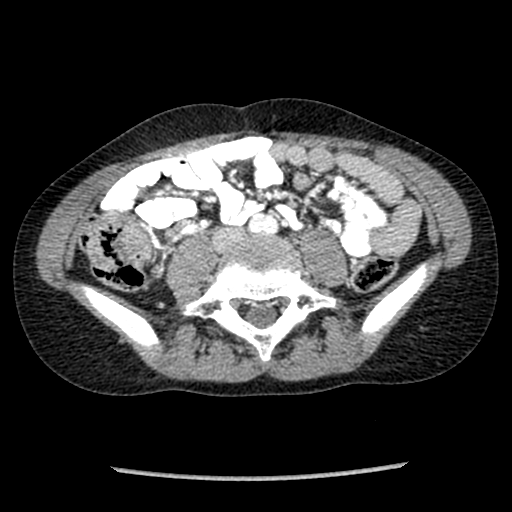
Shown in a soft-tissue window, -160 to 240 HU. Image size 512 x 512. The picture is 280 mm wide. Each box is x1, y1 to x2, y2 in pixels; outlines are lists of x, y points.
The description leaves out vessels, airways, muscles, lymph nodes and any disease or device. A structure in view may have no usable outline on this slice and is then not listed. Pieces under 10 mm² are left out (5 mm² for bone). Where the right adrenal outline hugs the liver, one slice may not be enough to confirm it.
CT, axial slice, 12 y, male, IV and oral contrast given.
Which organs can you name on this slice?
Large intestine and small intestine.
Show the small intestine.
Outline [252, 136, 272, 142, 292, 142, 302, 146, 306, 152, 318, 147, 328, 152, 359, 154, 373, 160, 397, 177, 404, 195, 420, 206, 416, 238, 399, 255, 379, 255, 373, 251, 354, 255, 347, 252, 338, 235, 321, 222, 322, 218, 336, 219, 341, 224, 344, 222, 342, 209, 327, 196, 334, 178, 343, 173, 336, 165, 321, 173, 308, 164, 298, 166, 279, 161, 277, 163, 284, 172, 283, 182, 257, 188, 254, 159, 230, 161, 221, 169, 223, 179, 248, 200, 258, 200, 265, 206, 243, 224, 221, 222, 219, 201, 212, 188, 181, 188, 167, 174, 161, 175, 154, 184, 143, 187, 130, 209, 102, 209, 99, 206, 110, 187, 138, 166]; outline [159, 197, 191, 199, 196, 203, 196, 214, 192, 217, 179, 219, 164, 228, 158, 228, 140, 218, 138, 223, 145, 232, 151, 247, 149, 249, 130, 247, 124, 240, 124, 230, 130, 214, 141, 203]; outline [277, 204, 283, 204, 294, 210, 297, 215, 297, 219, 300, 222, 303, 222, 304, 226, 300, 229, 291, 229, 287, 218, 274, 207]; x1=293 y1=172 x2=311 y2=189.
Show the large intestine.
Outline [107, 210, 121, 210, 125, 213, 123, 243, 129, 249, 145, 251, 149, 256, 149, 260, 142, 268, 145, 274, 145, 284, 140, 289, 134, 291, 116, 289, 100, 281, 94, 275, 88, 257, 79, 245, 79, 231, 86, 218, 91, 214]; x1=350 y1=256 x2=398 y2=293.
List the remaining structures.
Skeleton: outline [85, 287, 91, 288, 143, 318, 155, 334, 157, 342, 147, 346, 130, 337, 120, 327, 93, 306, 86, 296, 84, 289]; outline [234, 263, 261, 273, 277, 270, 278, 267, 284, 270, 289, 268, 292, 273, 298, 271, 302, 281, 319, 294, 333, 298, 335, 304, 308, 312, 274, 345, 269, 359, 263, 360, 252, 343, 215, 319, 202, 320, 184, 313, 186, 306, 199, 299, 216, 281, 218, 274] with a hole [279, 295, 287, 296, 290, 303, 276, 322, 265, 329, 258, 329, 244, 321, 229, 304, 233, 297, 260, 300]; outline [423, 265, 425, 268, 425, 277, 416, 292, 385, 324, 371, 333, 364, 332, 362, 329, 364, 322, 376, 305, 381, 301, 396, 296, 403, 291, 414, 278, 417, 270]
Outer skin contour: outline [274, 98, 315, 100, 348, 110, 433, 149, 456, 164, 474, 182, 491, 215, 498, 260, 498, 288, 493, 314, 474, 349, 452, 368, 425, 380, 401, 384, 354, 384, 295, 395, 213, 396, 186, 391, 107, 395, 78, 387, 52, 371, 38, 357, 24, 333, 13, 289, 16, 238, 22, 220, 36, 198, 56, 178, 93, 151, 160, 112, 190, 104, 243, 105]